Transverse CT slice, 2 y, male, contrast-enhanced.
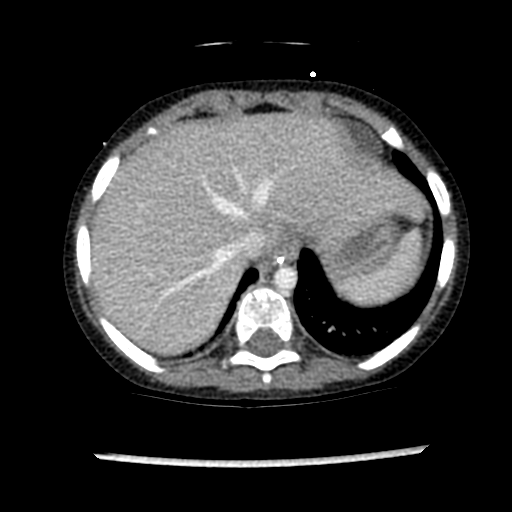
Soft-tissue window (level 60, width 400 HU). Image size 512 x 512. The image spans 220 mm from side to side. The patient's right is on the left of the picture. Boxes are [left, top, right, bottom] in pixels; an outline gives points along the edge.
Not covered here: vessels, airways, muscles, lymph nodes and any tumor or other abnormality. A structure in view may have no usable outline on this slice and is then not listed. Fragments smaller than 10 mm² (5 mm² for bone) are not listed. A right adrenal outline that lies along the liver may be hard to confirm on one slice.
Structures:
Liver: outline 282,113 339,118 361,155 383,160 418,192 426,205 424,219 421,222 406,216 385,219 349,235 327,253 319,250 309,237 271,239 245,267 215,329 206,339 187,351 168,356 143,349 109,319 94,290 91,226 118,169 135,152 178,123 199,118. The right lung is at [240, 270, 257, 288]. The spinal canal is at [251, 330, 279, 356]. The esophagus is at [271, 244, 291, 266]. Left lung at outline 305,250 315,259 316,265 333,299 350,314 350,317 338,326 334,322 335,317 333,315 329,319 323,319 320,323 323,326 327,325 319,337 313,335 302,322 294,300 301,277 298,265 302,260 302,253; outline 437,233 439,236 440,248 435,277 429,294 416,316 398,333 394,330 393,325 386,323 385,321 381,322 382,327 380,328 373,324 367,324 365,328 362,329 358,323 358,316 367,312 377,310 382,311 410,295 418,288 430,264; [395, 154, 426, 190]. Stomach: [331, 221, 400, 273]. Spleen: outline 415,226 419,228 421,236 420,266 412,286 405,293 387,303 371,307 362,307 348,302 336,293 333,285 338,276 358,274 374,269 391,253 400,236 410,232. The heart is at outline 344,118 355,120 368,127 381,142 381,151 375,155 366,155 360,152 346,130 343,122. Skeleton: [76, 226, 91, 283]; outline 114,157 117,157 119,161 115,173 102,194 97,199 94,200 92,196 92,189 96,177 104,164; outline 101,319 104,319 111,324 136,347 149,355 154,360 155,364 162,370 151,371 141,366 129,357 115,344 108,335 102,325; outline 282,350 294,352 298,356 298,359 294,361 280,363 269,370 263,370 251,364 233,363 231,361 231,358 240,351 247,351 261,358 268,358; [237, 288, 291, 343]; [263, 374, 270, 382]; outline 414,327 417,327 418,329 413,338 394,356 382,364 370,369 365,369 359,366 360,364 372,358 377,353; [382, 127, 401, 146]; [427, 172, 449, 214]; [438, 239, 454, 286]. Outer skin contour: outline 262,78 317,79 350,84 387,100 421,130 455,180 467,215 469,259 458,304 439,337 411,366 387,381 368,387 279,401 197,399 140,387 122,377 99,355 80,328 70,306 64,282 63,244 74,193 107,139 145,103 195,84.